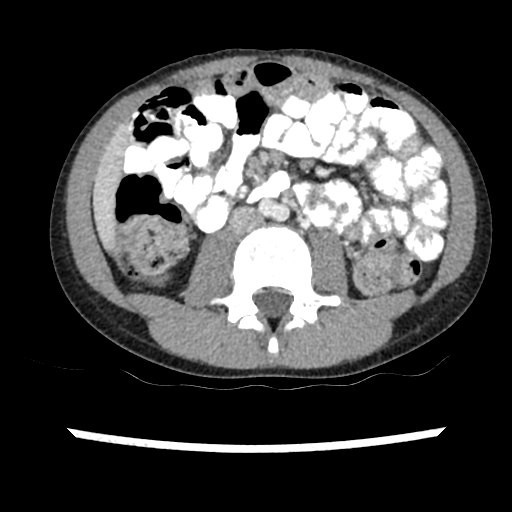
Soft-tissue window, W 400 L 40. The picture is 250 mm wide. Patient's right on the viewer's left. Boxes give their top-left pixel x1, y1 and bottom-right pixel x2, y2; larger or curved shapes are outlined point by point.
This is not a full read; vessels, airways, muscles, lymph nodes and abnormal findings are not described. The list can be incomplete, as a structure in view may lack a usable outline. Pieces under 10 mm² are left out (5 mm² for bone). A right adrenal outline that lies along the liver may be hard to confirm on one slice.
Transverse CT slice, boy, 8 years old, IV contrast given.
Outlined structures:
The liver is at outline [123, 123, 126, 126, 127, 137, 121, 173, 113, 195, 115, 245, 111, 251, 108, 251, 98, 232, 94, 213, 93, 192, 98, 168, 106, 145, 114, 131]; area 5.7 cm². Large bowel: outline [128, 173, 153, 174, 161, 184, 165, 198, 184, 210, 195, 229, 196, 239, 190, 244, 189, 254, 174, 271, 168, 286, 150, 288, 132, 281, 110, 255, 117, 244, 115, 194, 122, 176]; x1=186 y1=78 x2=214 y2=95; outline [265, 60, 283, 62, 299, 72, 326, 76, 331, 79, 333, 88, 316, 101, 308, 101, 299, 95, 292, 94, 281, 105, 275, 106, 270, 105, 255, 88, 241, 95, 231, 93, 223, 80, 228, 72]; outline [381, 235, 394, 236, 407, 251, 418, 257, 422, 262, 422, 271, 419, 280, 411, 287, 383, 295, 369, 296, 357, 289, 353, 273, 367, 245, 375, 237]; area 32.8 cm². Small bowel at outline [221, 72, 224, 72, 221, 76, 223, 85, 233, 98, 256, 91, 273, 108, 282, 106, 293, 96, 312, 104, 319, 102, 332, 92, 339, 80, 361, 84, 398, 103, 433, 142, 445, 171, 449, 220, 439, 256, 425, 261, 407, 249, 391, 232, 379, 233, 365, 244, 345, 239, 326, 227, 317, 226, 303, 215, 290, 187, 279, 197, 266, 196, 254, 204, 246, 202, 255, 186, 282, 169, 300, 182, 346, 180, 357, 190, 364, 208, 388, 204, 390, 200, 378, 192, 369, 176, 357, 167, 318, 158, 301, 159, 277, 149, 259, 148, 246, 159, 243, 181, 236, 190, 237, 203, 225, 225, 212, 232, 200, 229, 179, 202, 167, 197, 156, 174, 150, 171, 125, 172, 129, 124, 138, 106, 180, 82, 193, 96, 211, 95, 216, 90, 214, 75]; area 83.1 cm². Bone: outline [268, 227, 285, 227, 295, 232, 309, 252, 313, 291, 319, 296, 337, 296, 340, 299, 337, 305, 320, 305, 316, 309, 317, 318, 312, 323, 305, 320, 301, 327, 286, 328, 294, 317, 289, 310, 294, 297, 280, 286, 262, 286, 252, 294, 252, 301, 258, 310, 254, 315, 262, 325, 260, 330, 240, 328, 239, 320, 231, 322, 228, 319, 229, 308, 226, 304, 212, 302, 227, 297, 234, 289, 232, 273, 241, 241, 254, 230]; x1=268 y1=338 x2=277 y2=352. Body surface (skin): outline [231, 48, 260, 51, 304, 48, 356, 60, 417, 91, 458, 131, 475, 159, 487, 191, 491, 248, 477, 293, 447, 329, 388, 363, 346, 377, 212, 379, 179, 373, 131, 353, 101, 334, 75, 309, 54, 268, 50, 249, 50, 215, 60, 172, 76, 138, 110, 98, 140, 78, 190, 56].